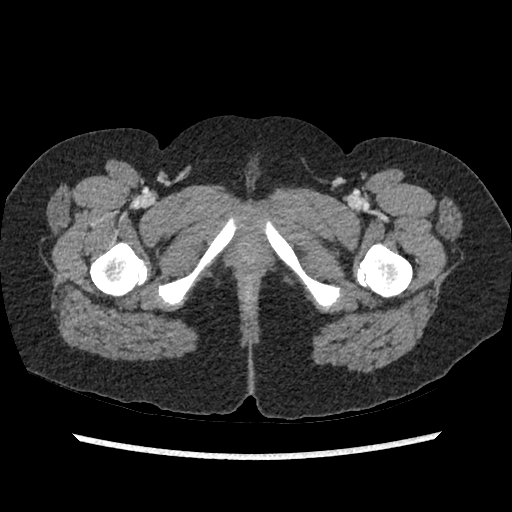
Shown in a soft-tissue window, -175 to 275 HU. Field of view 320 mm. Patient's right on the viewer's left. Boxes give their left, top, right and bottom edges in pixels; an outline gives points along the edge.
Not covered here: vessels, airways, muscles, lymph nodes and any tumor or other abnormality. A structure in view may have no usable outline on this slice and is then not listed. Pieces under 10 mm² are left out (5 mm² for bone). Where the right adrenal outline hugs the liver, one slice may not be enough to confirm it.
CT, axial slice, 10-year-old female, IV contrast given.
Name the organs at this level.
Right proximal femur and left proximal femur.
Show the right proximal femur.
At left=89, top=242, right=147, bottom=296.
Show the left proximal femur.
At left=357, top=244, right=412, bottom=296.
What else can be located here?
Other bones: outline (230, 219) (233, 220) (235, 226) (231, 239) (200, 270) (183, 297) (177, 303) (171, 304) (164, 301) (159, 295) (159, 287) (188, 276) (197, 267) (210, 244); outline (268, 222) (292, 249) (301, 268) (307, 276) (322, 284) (339, 288) (339, 296) (332, 304) (329, 306) (323, 306) (320, 304) (300, 276) (279, 256) (272, 247) (265, 232) (266, 224)
Skin surface: outline (224, 115) (295, 118) (315, 126) (345, 148) (378, 137) (404, 138) (435, 146) (460, 160) (482, 182) (510, 223) (510, 297) (497, 330) (439, 379) (414, 393) (369, 409) (304, 419) (268, 417) (250, 402) (219, 415) (175, 413) (74, 391) (34, 374) (22, 358) (1, 297) (1, 214) (17, 182) (46, 151) (80, 134) (132, 128) (167, 142) (202, 120)